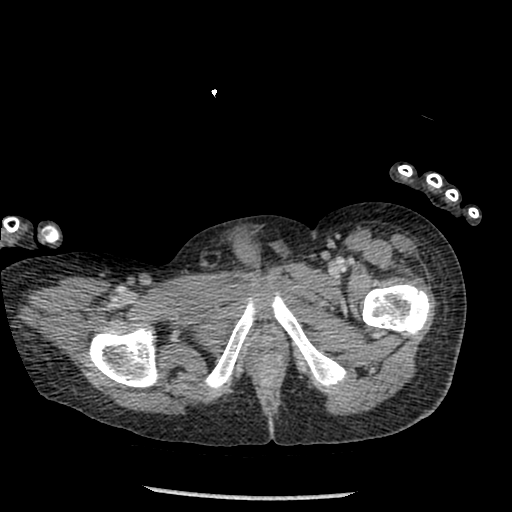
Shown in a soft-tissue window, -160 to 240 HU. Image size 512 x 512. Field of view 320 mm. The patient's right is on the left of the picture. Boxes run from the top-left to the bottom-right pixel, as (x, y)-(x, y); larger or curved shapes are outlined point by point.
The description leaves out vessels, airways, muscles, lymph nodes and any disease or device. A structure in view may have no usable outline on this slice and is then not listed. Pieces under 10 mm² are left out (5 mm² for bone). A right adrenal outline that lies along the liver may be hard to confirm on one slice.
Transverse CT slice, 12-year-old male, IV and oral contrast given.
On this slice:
- Rectum: outline (268, 357) (277, 357) (279, 359) (281, 365) (281, 372) (279, 379) (274, 386) (270, 388) (264, 388) (260, 385) (258, 380) (257, 370) (259, 363) (263, 359)
- Upper right femur: outline (141, 329) (147, 329) (154, 341) (153, 355) (156, 379) (153, 382) (145, 386) (127, 385) (111, 378) (94, 363) (90, 354) (90, 345) (95, 337) (99, 335) (124, 336)
- Upper left femur: outline (404, 284) (419, 288) (427, 296) (427, 311) (420, 328) (415, 331) (406, 331) (377, 327) (364, 322) (362, 319) (364, 300) (371, 290)
- Remaining bones: (4, 218)-(18, 232); (46, 226)-(57, 241); outline (250, 303) (252, 304) (253, 308) (253, 313) (251, 315) (251, 325) (241, 343) (231, 373) (222, 384) (217, 387) (213, 387) (208, 384) (206, 379) (217, 365) (228, 344) (234, 328); outline (277, 296) (296, 319) (308, 341) (320, 353) (334, 361) (344, 370) (345, 373) (343, 377) (337, 382) (326, 385) (315, 377) (300, 349) (275, 316) (272, 304); (398, 166)-(411, 176); (426, 174)-(441, 187); (445, 189)-(457, 200); (469, 208)-(477, 217)
- Body surface (skin): outline (362, 202) (397, 204) (424, 216) (451, 246) (463, 277) (465, 325) (451, 383) (439, 404) (410, 427) (387, 437) (339, 444) (216, 448) (156, 441) (100, 423) (53, 401) (33, 381) (17, 347) (1, 298) (1, 271) (20, 255) (17, 250) (1, 245) (1, 223) (7, 218) (20, 217) (55, 225) (67, 250) (103, 252) (157, 264) (169, 260) (198, 233) (222, 222) (247, 216) (276, 215) (312, 224) (334, 210); outline (399, 164) (407, 164) (417, 170) (432, 172) (443, 177) (458, 191) (468, 204) (475, 203) (480, 207) (483, 215) (481, 222) (477, 226) (471, 226) (466, 222) (466, 218) (441, 209) (419, 191) (399, 182) (393, 175) (394, 168)